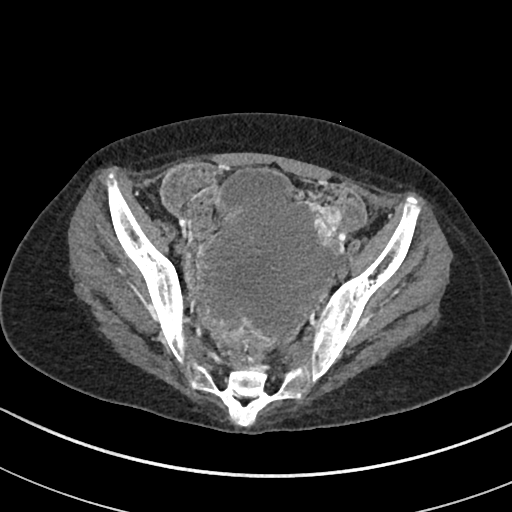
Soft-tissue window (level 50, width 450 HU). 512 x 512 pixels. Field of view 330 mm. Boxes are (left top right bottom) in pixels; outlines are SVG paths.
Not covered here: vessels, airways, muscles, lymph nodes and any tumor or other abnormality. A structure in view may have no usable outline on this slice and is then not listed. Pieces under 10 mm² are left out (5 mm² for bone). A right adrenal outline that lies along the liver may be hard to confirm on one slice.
Pediatric CT, axial slice, female, 11 years old, contrast given.
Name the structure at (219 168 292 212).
Bladder.
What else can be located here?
Uterus with cervix: outline M283 193L300 202L309 201L320 206L335 204L339 208L341 219L333 231L339 253L328 293L288 341L273 345L252 333L223 326L203 312L196 258L200 246L220 228L225 217Z
Rectum: outline M202 317L209 319L221 327L237 332L241 338L242 348L240 350H235L219 344L212 333L203 324Z
Gonad: (338 262 347 280)
Bone: outline M114 181L145 236L175 269L182 296L181 334L185 353L181 361L165 339L142 273L125 252L116 235L108 195V184L112 186Z; outline M197 366L205 370L215 387L221 392L228 387L229 377L232 372L248 371L254 368H258L265 374L266 378L262 390L269 396L280 390L287 374L290 372L301 369L305 374V380L299 397H283L272 400L257 412L250 423L242 425L231 416L228 407L218 395L192 385L196 379L193 371Z with a hole M240 395H248L256 399L243 407L234 398Z; outline M409 197L416 200L415 205L419 211L402 262L368 298L354 332L353 330L326 371L313 380L312 351L316 334L330 312L328 308L322 314L330 298L343 284L365 271L383 251L400 222Z
Body surface (skin): outline M238 112L290 114L333 122L395 148L434 174L457 199L510 275V357L479 384L411 411L337 427L254 435L216 431L108 403L66 387L23 361L1 335V277L41 212L79 168L108 144L173 122Z